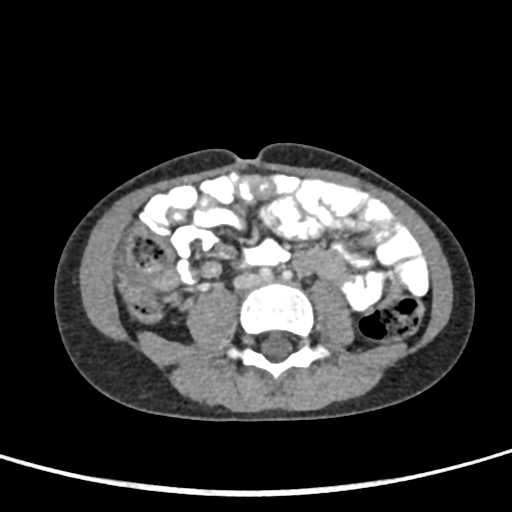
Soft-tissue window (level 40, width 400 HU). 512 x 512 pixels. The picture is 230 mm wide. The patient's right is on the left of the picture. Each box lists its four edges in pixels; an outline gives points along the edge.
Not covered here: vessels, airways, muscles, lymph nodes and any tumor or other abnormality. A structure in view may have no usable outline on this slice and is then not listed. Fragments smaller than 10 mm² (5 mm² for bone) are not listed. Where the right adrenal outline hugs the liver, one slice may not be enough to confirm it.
CT, axial slice, female, 4 years old, with contrast.
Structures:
Small intestine at outline (232, 171) (308, 176) (352, 186) (374, 195) (399, 217) (421, 247) (430, 274) (428, 293) (420, 296) (404, 290) (393, 291) (357, 312) (335, 284) (314, 273) (301, 277) (288, 261) (277, 267) (234, 268) (232, 265) (240, 257) (241, 247) (258, 244) (266, 233) (254, 217) (243, 234) (227, 226) (217, 230) (222, 240) (214, 244) (209, 257) (223, 265) (220, 275) (202, 278) (194, 286) (181, 285) (160, 293) (158, 281) (175, 266) (177, 251) (168, 239) (138, 219) (139, 210) (162, 190). Large intestine: outline (135, 223) (167, 241) (175, 252) (173, 266) (156, 280) (163, 317) (152, 324) (142, 323) (131, 315) (116, 284) (115, 261) (118, 245) (126, 230); outline (399, 293) (412, 295) (423, 304) (423, 314) (416, 332) (401, 341) (390, 343) (375, 343) (363, 338) (356, 328) (358, 318) (386, 297). Skeleton: outline (306, 346) (312, 351) (315, 351) (318, 348) (323, 348) (327, 352) (321, 357) (313, 359) (305, 367) (290, 366) (283, 370) (276, 377) (268, 370) (255, 365) (246, 364) (244, 363) (241, 357) (233, 357) (230, 354) (232, 349) (235, 349) (240, 352) (249, 349) (261, 354) (270, 363) (277, 364) (285, 361) (293, 353) (299, 351); outline (271, 284) (295, 288) (305, 296) (312, 314) (312, 324) (306, 335) (286, 329) (268, 329) (257, 333) (249, 333) (245, 330) (240, 319) (244, 302) (253, 291). The outer skin contour is at outline (280, 143) (314, 146) (347, 157) (413, 196) (446, 225) (466, 257) (474, 290) (473, 322) (456, 362) (436, 383) (407, 400) (372, 411) (323, 419) (200, 421) (139, 411) (104, 395) (85, 379) (72, 362) (55, 314) (56, 270) (76, 226) (111, 191) (167, 160) (214, 149) (248, 155).